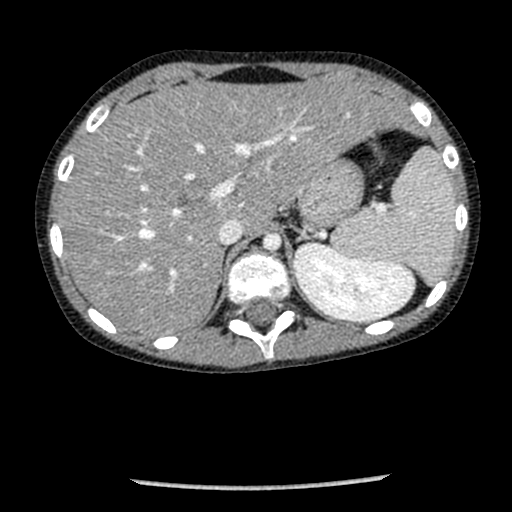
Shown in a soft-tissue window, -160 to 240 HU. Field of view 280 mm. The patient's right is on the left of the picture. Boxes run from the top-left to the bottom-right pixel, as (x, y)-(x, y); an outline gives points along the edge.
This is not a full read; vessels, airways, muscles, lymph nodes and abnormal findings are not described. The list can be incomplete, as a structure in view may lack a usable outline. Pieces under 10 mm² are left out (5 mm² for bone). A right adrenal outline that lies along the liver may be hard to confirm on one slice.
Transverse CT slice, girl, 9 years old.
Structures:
Vertebral canal: (246, 300)-(276, 325). The liver is at outline (196, 82) (319, 82) (350, 86) (401, 104) (419, 122) (428, 137) (426, 139) (401, 128) (374, 133) (325, 163) (290, 201) (279, 205) (272, 218) (260, 228) (245, 235) (239, 221) (226, 221) (217, 232) (220, 242) (217, 284) (207, 314) (180, 331) (159, 335) (144, 333) (105, 315) (76, 285) (61, 234) (64, 194) (79, 154) (114, 113) (149, 94). Spleen: outline (424, 146) (435, 150) (441, 158) (451, 184) (455, 212) (451, 257) (445, 271) (432, 286) (405, 263) (392, 259) (350, 257) (337, 250) (330, 241) (331, 232) (363, 207) (377, 213) (393, 208) (392, 185) (410, 158). Stomach at outline (337, 158) (350, 160) (361, 170) (364, 179) (361, 200) (352, 213) (336, 223) (323, 228) (314, 227) (307, 223) (300, 213) (300, 194) (311, 178). Large bowel: (372, 141)-(381, 156). The right adrenal is at (218, 247)-(225, 282). Left adrenal at (291, 225)-(314, 241). The left kidney is at outline (309, 242) (323, 244) (355, 260) (402, 264) (413, 274) (413, 293) (403, 306) (374, 320) (351, 321) (330, 315) (308, 299) (295, 274) (295, 251). Bone: (50, 225)-(62, 256); (58, 156)-(73, 180); (86, 107)-(107, 131); (88, 309)-(115, 333); (154, 336)-(177, 349); (229, 254)-(289, 300); outline (286, 311) (293, 312) (293, 319) (278, 334) (272, 346) (271, 357) (267, 357) (261, 347) (252, 338) (246, 335) (238, 334) (229, 327) (230, 322) (232, 320) (237, 319) (245, 322) (253, 332) (256, 332) (262, 336) (266, 336) (273, 329) (276, 320); (366, 321)-(393, 334); (411, 102)-(431, 126); (426, 281)-(445, 306); (442, 146)-(458, 168); (456, 205)-(467, 230). The body surface (skin) is at outline (179, 49) (321, 50) (363, 54) (404, 73) (440, 106) (461, 135) (473, 160) (479, 187) (480, 221) (477, 248) (465, 287) (452, 310) (438, 325) (419, 337) (370, 353) (311, 365) (245, 373) (200, 373) (134, 361) (92, 344) (73, 328) (52, 292) (36, 240) (34, 210) (42, 168) (63, 129) (104, 83) (146, 57).